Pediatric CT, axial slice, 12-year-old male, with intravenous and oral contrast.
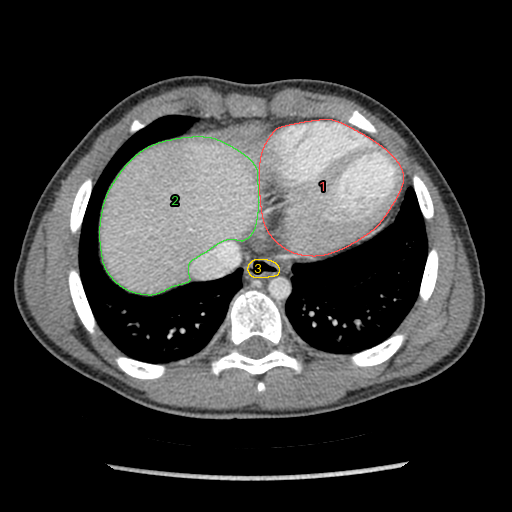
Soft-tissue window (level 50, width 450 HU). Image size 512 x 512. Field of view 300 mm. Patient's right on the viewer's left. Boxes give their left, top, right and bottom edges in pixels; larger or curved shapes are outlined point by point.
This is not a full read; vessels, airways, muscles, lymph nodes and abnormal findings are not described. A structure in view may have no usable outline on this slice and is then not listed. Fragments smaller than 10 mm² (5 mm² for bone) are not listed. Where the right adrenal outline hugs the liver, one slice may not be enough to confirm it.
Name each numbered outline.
1: heart
2: liver
3: esophagus
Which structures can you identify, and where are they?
Right lung: outline (165, 116) (183, 116) (191, 121) (180, 133) (139, 148) (111, 178) (97, 211) (97, 262) (114, 286) (137, 298) (159, 298) (195, 282) (225, 278) (238, 270) (241, 285) (229, 299) (221, 322) (199, 350) (189, 355) (138, 358) (123, 351) (110, 338) (92, 310) (80, 272) (80, 238) (92, 192) (110, 161) (137, 132) with a hole (129, 321) (140, 322) (137, 336) (131, 335) (137, 330) (134, 326) (125, 326) with a hole (174, 325) (182, 325) (188, 332) (177, 334) (168, 341) (165, 334). The liver is at outline (192, 136) (220, 140) (253, 162) (257, 169) (259, 202) (255, 228) (248, 238) (224, 240) (193, 259) (188, 265) (188, 282) (151, 295) (129, 291) (112, 279) (102, 262) (99, 226) (106, 194) (120, 171) (140, 151) (158, 142). The spinal canal is at left=240, top=335, right=268, bottom=358. Esophagus at left=247, top=259, right=279, bottom=277. Heart at outline (319, 119) (341, 122) (385, 148) (399, 163) (403, 183) (386, 215) (369, 233) (328, 254) (301, 255) (278, 244) (264, 225) (259, 195) (259, 162) (264, 144) (276, 128). The left lung is at outline (408, 189) (415, 194) (427, 241) (419, 289) (409, 310) (386, 337) (373, 344) (357, 349) (347, 345) (338, 351) (310, 344) (297, 332) (286, 313) (286, 302) (293, 289) (293, 266) (323, 262) (372, 240) (395, 221) with a hole (304, 304) (316, 312) (313, 318) (301, 309) with a hole (328, 315) (338, 320) (337, 326) (328, 321) with a hole (355, 317) (364, 323) (359, 331) (351, 322). The bones are at outline (72, 271) (74, 271) (79, 278) (93, 317) (94, 324) (92, 328) (93, 331) (91, 332) (84, 325) (78, 315) (70, 293) (69, 275); outline (88, 180) (91, 183) (91, 189) (87, 200) (87, 204) (79, 226) (75, 231) (72, 231) (70, 227) (70, 215) (73, 201) (80, 187); left=117, top=357, right=163, bottom=379; left=131, top=120, right=143, bottom=130; outline (234, 351) (242, 356) (252, 359) (260, 359) (274, 351) (280, 351) (285, 355) (293, 358) (297, 362) (299, 369) (297, 370) (289, 366) (278, 365) (262, 373) (252, 374) (241, 368) (230, 367) (221, 369) (216, 374) (214, 373) (212, 365); left=230, top=291, right=281, bottom=344; left=349, top=111, right=375, bottom=131; outline (397, 335) (402, 336) (401, 343) (398, 348) (384, 361) (370, 366) (360, 366) (354, 362) (354, 359) (361, 356) (371, 348); outline (415, 176) (423, 182) (432, 201) (433, 214) (428, 218) (422, 212) (418, 201) (418, 197) (414, 187); left=420, top=250, right=438, bottom=300. Skin surface: outline (177, 76) (210, 76) (248, 84) (297, 78) (332, 82) (373, 98) (406, 125) (444, 177) (461, 208) (483, 282) (484, 309) (479, 327) (468, 348) (453, 364) (421, 383) (325, 413) (269, 419) (202, 419) (164, 413) (136, 403) (74, 370) (41, 344) (22, 318) (14, 294) (18, 257) (40, 196) (71, 151) (114, 106) (150, 84).